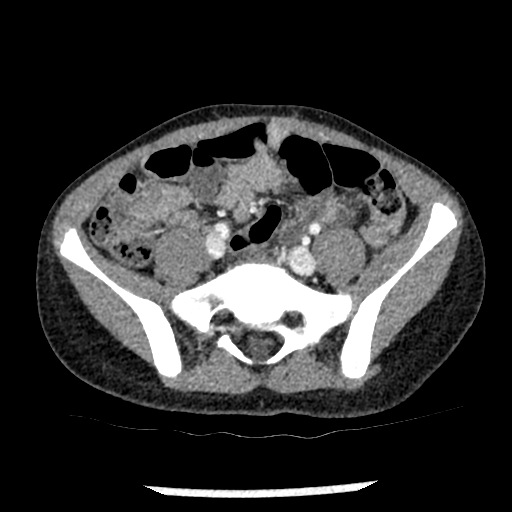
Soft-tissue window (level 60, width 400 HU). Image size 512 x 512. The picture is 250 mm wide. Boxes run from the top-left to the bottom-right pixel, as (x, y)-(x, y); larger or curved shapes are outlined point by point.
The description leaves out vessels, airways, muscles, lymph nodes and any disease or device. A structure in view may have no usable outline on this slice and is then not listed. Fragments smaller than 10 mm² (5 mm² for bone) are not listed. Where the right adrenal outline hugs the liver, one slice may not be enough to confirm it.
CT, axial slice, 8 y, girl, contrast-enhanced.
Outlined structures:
Large intestine: outline (129, 169) (140, 172) (147, 179) (146, 185) (131, 208) (131, 216) (137, 224) (150, 228) (157, 234) (152, 260) (138, 268) (126, 266) (116, 260) (107, 251) (98, 247) (88, 232) (88, 224) (96, 206); outline (272, 203) (277, 204) (282, 209) (283, 217) (273, 236) (270, 246) (262, 251) (237, 257) (233, 256) (227, 247) (227, 242) (230, 236) (239, 228) (260, 218) (266, 212) (268, 205); outline (324, 142) (366, 150) (394, 175) (405, 200) (406, 214) (402, 229) (387, 244) (376, 247) (364, 239) (361, 230) (370, 225) (376, 216) (359, 189) (334, 184) (332, 171) (321, 148); about 24.4 cm² on this slice. Small intestine: outline (251, 121) (268, 122) (316, 140) (329, 168) (331, 183) (341, 190) (359, 192) (373, 219) (361, 226) (339, 226) (327, 231) (321, 229) (318, 221) (310, 221) (300, 243) (291, 247) (284, 243) (275, 245) (274, 239) (281, 224) (296, 214) (293, 202) (304, 195) (302, 184) (296, 180) (287, 182) (280, 194) (244, 189) (232, 210) (194, 201) (196, 208) (213, 216) (212, 221) (200, 226) (199, 231) (182, 225) (158, 230) (134, 217) (132, 210) (149, 184) (140, 165) (146, 155) (166, 146) (227, 132); about 39.2 cm² on this slice. Skeleton: outline (71, 228) (75, 229) (89, 258) (109, 279) (121, 288) (141, 298) (148, 299) (160, 307) (173, 333) (181, 363) (181, 369) (175, 376) (167, 376) (159, 372) (154, 363) (142, 323) (133, 309) (104, 281) (60, 253) (60, 245) (64, 235); outline (251, 263) (266, 264) (313, 291) (347, 294) (352, 308) (343, 321) (330, 327) (316, 342) (295, 349) (272, 363) (267, 361) (284, 344) (284, 337) (276, 330) (241, 321) (225, 307) (211, 316) (210, 327) (203, 332) (172, 308) (172, 301) (178, 294) (201, 287) (243, 264) with a hole (285, 310) (300, 311) (304, 315) (305, 326) (290, 330) (273, 324); outline (223, 335) (227, 335) (232, 343) (251, 362) (245, 362) (231, 354) (225, 348) (219, 346) (217, 342); outline (436, 202) (447, 206) (453, 213) (456, 220) (455, 227) (408, 269) (386, 294) (374, 324) (370, 359) (365, 372) (358, 378) (346, 376) (342, 371) (341, 355) (353, 317) (365, 298) (385, 283) (414, 254) (424, 236) (432, 207). The outer skin contour is at outline (217, 104) (298, 105) (336, 114) (421, 161) (462, 197) (483, 251) (485, 280) (481, 303) (455, 350) (403, 402) (379, 413) (349, 419) (301, 415) (204, 415) (155, 410) (123, 401) (92, 387) (72, 373) (53, 351) (40, 322) (35, 289) (39, 239) (53, 204) (75, 179) (135, 138) (175, 116).